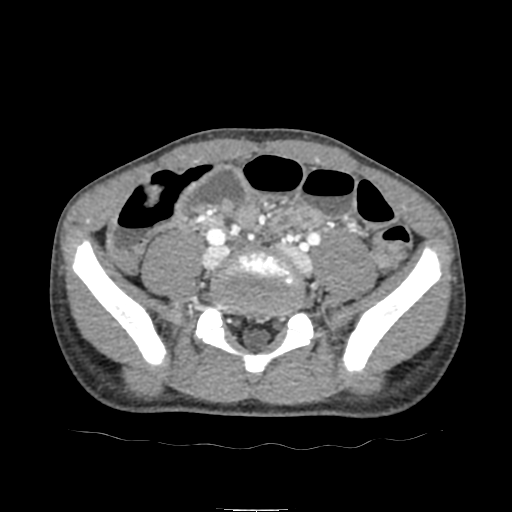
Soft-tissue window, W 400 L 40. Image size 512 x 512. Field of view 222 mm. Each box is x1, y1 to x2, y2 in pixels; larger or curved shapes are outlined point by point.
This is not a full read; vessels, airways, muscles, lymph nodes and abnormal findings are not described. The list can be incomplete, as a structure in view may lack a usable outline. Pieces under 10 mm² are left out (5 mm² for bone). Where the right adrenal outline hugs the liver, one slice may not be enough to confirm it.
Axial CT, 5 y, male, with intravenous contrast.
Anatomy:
Large bowel at outline [207, 162, 213, 162, 215, 168, 184, 190, 177, 203, 175, 215, 169, 221, 147, 234, 139, 270, 129, 274, 117, 269, 109, 259, 106, 236, 111, 219, 126, 194, 160, 168, 180, 169]; outline [362, 177, 368, 178, 376, 185, 411, 233, 412, 249, 409, 257, 400, 267, 388, 273, 383, 273, 372, 258, 371, 231, 356, 214, 354, 191, 357, 182]; area 15.9 cm². Small bowel: outline [261, 153, 288, 156, 308, 170, 327, 168, 350, 173, 355, 179, 352, 211, 327, 220, 317, 229, 286, 227, 262, 243, 262, 230, 270, 219, 302, 205, 297, 199, 266, 197, 259, 203, 258, 231, 246, 229, 231, 217, 226, 217, 221, 227, 205, 229, 202, 221, 217, 211, 209, 208, 148, 239, 152, 231, 176, 217, 180, 200, 188, 188, 213, 174, 219, 163, 240, 166]; area 18.3 cm². Bone: outline [86, 242, 90, 245, 106, 275, 149, 317, 164, 348, 163, 358, 159, 363, 151, 363, 145, 359, 131, 336, 100, 303, 74, 270, 76, 251]; outline [209, 308, 213, 308, 219, 313, 221, 318, 221, 326, 223, 330, 224, 339, 229, 346, 230, 350, 222, 349, 207, 343, 197, 335, 196, 329, 198, 321, 204, 311]; x1=241 y1=256 x2=283 y2=273; outline [297, 314, 305, 315, 311, 323, 313, 332, 308, 343, 272, 357, 259, 371, 248, 370, 245, 365, 245, 357, 247, 355, 270, 354, 276, 350, 282, 344, 286, 337, 289, 320]; outline [427, 249, 437, 257, 439, 278, 390, 326, 374, 346, 363, 367, 358, 370, 348, 369, 344, 363, 344, 355, 350, 336, 361, 317, 402, 283]. The body surface (skin) is at outline [219, 128, 299, 129, 328, 136, 416, 184, 444, 210, 459, 247, 465, 315, 459, 344, 449, 366, 434, 388, 419, 402, 399, 413, 378, 418, 136, 413, 100, 402, 75, 378, 56, 338, 49, 297, 54, 235, 64, 208, 82, 188, 104, 174, 177, 139].